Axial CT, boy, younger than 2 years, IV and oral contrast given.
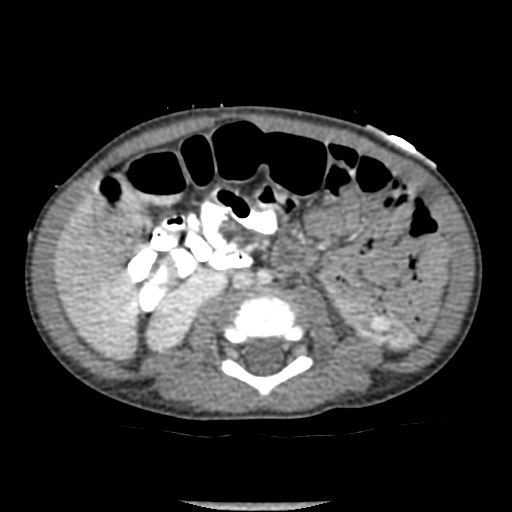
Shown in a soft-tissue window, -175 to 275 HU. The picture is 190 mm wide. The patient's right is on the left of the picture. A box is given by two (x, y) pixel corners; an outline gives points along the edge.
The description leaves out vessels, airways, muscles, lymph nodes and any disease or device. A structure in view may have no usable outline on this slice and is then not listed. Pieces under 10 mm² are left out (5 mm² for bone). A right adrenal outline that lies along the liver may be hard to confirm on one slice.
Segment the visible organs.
Liver at outline (87, 196) (91, 199) (99, 237) (129, 276) (136, 295) (137, 348) (134, 355) (124, 362) (107, 358) (86, 343) (67, 316) (56, 288) (53, 258) (57, 238) (72, 212); about 12.0 cm² on this slice. The large intestine is at outline (238, 119) (253, 121) (264, 129) (293, 132) (324, 141) (329, 159) (319, 193) (313, 196) (294, 194) (299, 206) (283, 220) (273, 208) (263, 207) (255, 200) (256, 189) (264, 182) (280, 192) (289, 192) (269, 179) (265, 170) (245, 183) (216, 179) (205, 188) (190, 185) (177, 202) (149, 204) (151, 225) (146, 238) (125, 261) (116, 257) (104, 241) (95, 219) (93, 196) (97, 179) (107, 171) (121, 170) (130, 159) (141, 153) (172, 147) (190, 134); outline (331, 267) (342, 269) (353, 276) (370, 293) (377, 305) (417, 340) (417, 344) (406, 350) (392, 349) (353, 329) (341, 316) (319, 280) (319, 272); about 26.5 cm² on this slice. Small intestine at outline (332, 141) (362, 150) (387, 163) (423, 197) (440, 223) (448, 248) (449, 272) (440, 309) (425, 337) (417, 335) (385, 309) (351, 271) (329, 264) (303, 271) (258, 264) (233, 270) (201, 267) (167, 291) (148, 312) (142, 312) (127, 263) (144, 245) (163, 215) (176, 208) (196, 207) (213, 187) (231, 185) (241, 188) (257, 207) (273, 211) (284, 225) (307, 202) (321, 194) (330, 167) (329, 143); about 40.1 cm² on this slice. Right kidney: outline (203, 270) (223, 273) (227, 278) (227, 284) (201, 305) (184, 337) (177, 345) (167, 350) (150, 348) (146, 342) (146, 330) (158, 305) (191, 276); about 4.5 cm² on this slice. Skeleton at outline (300, 356) (305, 356) (310, 359) (310, 366) (305, 370) (280, 382) (266, 394) (262, 394) (255, 387) (245, 381) (226, 374) (221, 368) (222, 364) (226, 360) (231, 360) (253, 376) (268, 377) (279, 373); (226, 297)-(301, 342). The outer skin contour is at outline (198, 108) (289, 109) (366, 125) (407, 142) (439, 170) (462, 201) (473, 223) (481, 255) (481, 287) (466, 336) (437, 372) (416, 387) (369, 406) (298, 419) (199, 421) (168, 417) (117, 401) (83, 383) (55, 358) (33, 322) (25, 291) (27, 241) (41, 209) (71, 174) (118, 135) (150, 119).